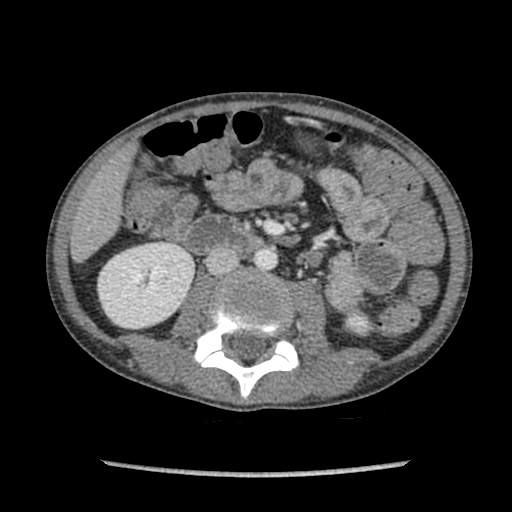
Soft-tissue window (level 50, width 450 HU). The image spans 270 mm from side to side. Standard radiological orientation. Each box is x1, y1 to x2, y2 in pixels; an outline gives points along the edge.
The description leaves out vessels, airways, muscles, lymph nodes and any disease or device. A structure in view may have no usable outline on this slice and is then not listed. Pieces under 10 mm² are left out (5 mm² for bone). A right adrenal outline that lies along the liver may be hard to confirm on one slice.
Axial CT, 12-year-old male, contrast-enhanced.
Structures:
- Liver: outline [134, 140, 138, 145, 122, 187, 121, 222, 116, 231, 97, 250, 82, 262, 75, 263, 71, 257, 71, 233, 82, 195, 97, 170, 118, 149]
- Right kidney: outline [147, 242, 167, 242, 184, 249, 193, 260, 193, 276, 185, 297, 167, 318, 142, 329, 122, 327, 112, 322, 102, 308, 96, 289, 98, 275, 110, 258]
- Large intestine: outline [236, 109, 255, 111, 263, 120, 264, 130, 254, 143, 237, 149, 224, 171, 200, 167, 182, 177, 175, 173, 171, 175, 173, 183, 197, 198, 197, 207, 181, 236, 156, 239, 131, 231, 124, 217, 126, 186, 141, 152, 143, 134, 175, 118]; x1=321 y1=131 x2=345 y2=147; outline [364, 143, 395, 152, 418, 172, 423, 181, 424, 197, 445, 239, 440, 259, 427, 267, 437, 277, 437, 297, 419, 308, 417, 325, 397, 337, 377, 332, 375, 319, 407, 290, 407, 280, 416, 268, 388, 236, 392, 214, 364, 187, 347, 153, 349, 145]
- Duodenum: outline [205, 215, 224, 216, 234, 222, 244, 233, 261, 238, 267, 243, 246, 258, 240, 257, 238, 252, 228, 245, 221, 245, 205, 254, 197, 255, 189, 250, 182, 238, 188, 227]
- Small intestine: outline [260, 156, 271, 158, 283, 170, 294, 164, 299, 168, 318, 170, 332, 167, 350, 173, 361, 191, 381, 202, 389, 213, 390, 221, 382, 235, 394, 244, 405, 260, 405, 272, 399, 283, 385, 292, 365, 289, 358, 308, 337, 312, 329, 307, 326, 298, 329, 262, 338, 252, 353, 249, 357, 244, 346, 235, 341, 216, 333, 208, 320, 182, 311, 175, 304, 178, 300, 196, 292, 201, 242, 211, 218, 207, 211, 198, 203, 172, 244, 172]
- Stomach: x1=294 y1=132 x2=319 y2=154
- Left kidney: x1=343 y1=310 x2=372 y2=337
- Bones: outline [219, 311, 229, 316, 233, 321, 238, 317, 241, 323, 246, 324, 244, 327, 240, 326, 231, 332, 227, 331, 221, 334, 222, 346, 220, 350, 225, 357, 244, 368, 250, 368, 269, 360, 275, 354, 277, 344, 285, 341, 292, 345, 295, 350, 297, 365, 290, 370, 274, 370, 263, 374, 244, 397, 240, 390, 240, 384, 233, 375, 218, 367, 203, 367, 194, 356, 198, 347, 198, 339, 218, 325, 215, 316]; x1=259 y1=324 x2=276 y2=332
- Skin surface: outline [229, 92, 304, 93, 360, 108, 412, 140, 437, 164, 453, 186, 471, 236, 471, 278, 465, 303, 454, 328, 438, 351, 389, 387, 355, 401, 315, 409, 223, 410, 147, 387, 111, 371, 90, 356, 60, 320, 48, 288, 46, 243, 54, 209, 71, 177, 98, 147, 135, 122, 185, 100]